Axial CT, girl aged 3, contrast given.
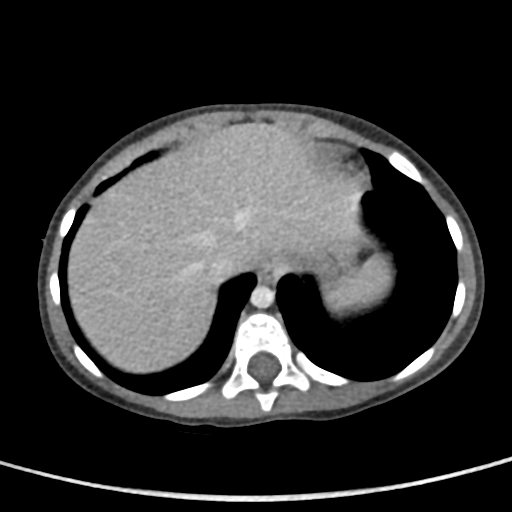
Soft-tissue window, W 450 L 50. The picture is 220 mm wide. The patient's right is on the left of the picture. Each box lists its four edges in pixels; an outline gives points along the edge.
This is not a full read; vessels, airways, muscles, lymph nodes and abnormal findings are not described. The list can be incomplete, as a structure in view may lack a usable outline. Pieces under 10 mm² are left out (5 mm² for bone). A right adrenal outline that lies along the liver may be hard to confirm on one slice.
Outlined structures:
The spinal canal is at left=250, top=353, right=278, bottom=380. Right lung at outline (83, 207) (86, 208) (85, 212) (67, 250) (67, 303) (84, 344) (107, 370) (121, 380) (147, 380) (184, 364) (206, 341) (224, 285) (246, 274) (254, 276) (255, 284) (239, 312) (227, 354) (208, 379) (167, 393) (136, 391) (106, 372) (77, 340) (65, 311) (60, 273) (65, 240) (77, 213). The left lung is at outline (364, 151) (378, 154) (427, 193) (442, 215) (455, 247) (457, 272) (451, 312) (436, 339) (400, 370) (386, 377) (365, 380) (346, 377) (317, 365) (290, 336) (276, 296) (281, 280) (291, 276) (303, 284) (313, 284) (326, 321) (340, 336) (357, 339) (367, 336) (378, 325) (396, 293) (401, 271) (392, 240) (367, 216) (365, 200) (376, 188). Heart at left=311, top=142, right=368, bottom=191. Esophagus: left=262, top=255, right=289, bottom=279. Liver at outline (248, 123) (273, 126) (305, 144) (309, 164) (319, 185) (350, 201) (359, 240) (334, 241) (306, 251) (283, 249) (256, 257) (245, 269) (231, 273) (213, 285) (207, 326) (189, 353) (152, 371) (131, 371) (115, 365) (90, 339) (72, 305) (69, 265) (80, 228) (96, 204) (128, 176) (215, 132). Spleen: outline (377, 252) (386, 258) (392, 274) (390, 285) (384, 296) (365, 307) (340, 312) (330, 310) (322, 294) (322, 282) (342, 276) (360, 266). Stomach at left=303, top=243, right=355, bottom=276. The bones are at left=50, top=273, right=59, bottom=303; left=60, top=209, right=74, bottom=236; left=75, top=347, right=100, bottom=376; left=166, top=384, right=208, bottom=400; outline (263, 315) (271, 316) (279, 323) (290, 347) (291, 362) (305, 376) (308, 387) (303, 390) (291, 383) (274, 385) (274, 380) (282, 370) (282, 365) (278, 357) (272, 352) (260, 349) (249, 358) (246, 367) (246, 372) (258, 383) (258, 386) (242, 389) (233, 397) (227, 398) (222, 391) (237, 364) (235, 344) (239, 328) (251, 316); left=257, top=392, right=277, bottom=410; outline (299, 353) (301, 353) (315, 366) (339, 376) (346, 381) (339, 385) (333, 385) (314, 379) (305, 371) (298, 361) (297, 356); left=389, top=152, right=421, bottom=181; outline (430, 349) (433, 349) (431, 357) (420, 368) (404, 377) (396, 379) (396, 377) (412, 362); left=447, top=216, right=462, bottom=249; left=454, top=283, right=465, bottom=315. Skin surface at outline (253, 102) (307, 104) (352, 114) (392, 134) (426, 161) (463, 208) (477, 239) (483, 265) (483, 302) (473, 334) (458, 356) (430, 379) (378, 405) (335, 419) (277, 421) (247, 427) (202, 427) (143, 415) (96, 396) (61, 367) (48, 344) (42, 323) (39, 301) (41, 258) (59, 206) (83, 174) (115, 142) (142, 125) (188, 108).